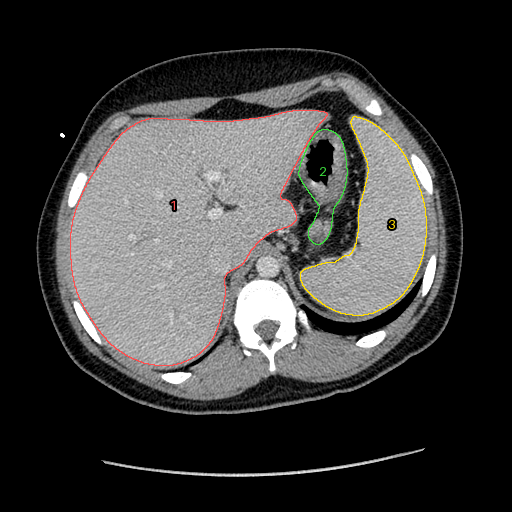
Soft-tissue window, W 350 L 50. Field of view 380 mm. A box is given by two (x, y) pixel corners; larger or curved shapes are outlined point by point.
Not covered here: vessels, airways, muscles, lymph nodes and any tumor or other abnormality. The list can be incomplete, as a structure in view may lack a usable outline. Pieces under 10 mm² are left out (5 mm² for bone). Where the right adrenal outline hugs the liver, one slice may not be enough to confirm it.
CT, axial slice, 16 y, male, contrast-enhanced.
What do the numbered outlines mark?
1: liver
2: stomach
3: spleen
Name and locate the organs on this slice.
- Liver: outline (292, 110) (327, 113) (307, 142) (280, 194) (282, 199) (291, 203) (296, 220) (267, 234) (241, 265) (226, 274) (223, 308) (212, 340) (196, 356) (173, 365) (143, 363) (116, 349) (100, 333) (80, 302) (70, 259) (70, 232) (76, 206) (86, 183) (108, 149) (127, 128) (148, 118) (232, 121)
- Spinal canal: outline (266, 320) (271, 320) (277, 324) (276, 332) (271, 337) (262, 337) (256, 331) (256, 327) (261, 322)
- Stomach: outline (321, 129) (331, 130) (340, 137) (345, 152) (347, 175) (343, 193) (333, 209) (329, 234) (322, 243) (315, 244) (308, 237) (308, 228) (319, 206) (302, 183) (298, 171) (310, 140)
- Spleen: outline (353, 116) (378, 126) (401, 149) (421, 191) (426, 216) (423, 255) (411, 283) (393, 303) (363, 315) (340, 313) (325, 306) (304, 288) (300, 280) (303, 269) (334, 262) (348, 255) (356, 242) (358, 209) (368, 168) (350, 123)
- Left lung: outline (412, 292) (414, 294) (412, 299) (394, 319) (378, 327) (368, 329) (366, 331) (360, 331) (357, 333) (335, 333) (332, 331) (327, 331) (317, 325) (308, 316) (307, 313) (308, 311) (311, 311) (318, 316) (333, 322) (341, 322) (343, 324) (357, 324) (359, 322) (366, 322) (381, 316) (400, 303)
- Bones: outline (80, 173) (83, 173) (86, 176) (86, 179) (76, 202) (71, 206) (68, 203) (69, 194) (74, 181); outline (75, 302) (77, 302) (81, 306) (95, 328) (100, 340) (99, 342) (96, 341) (82, 325) (74, 308); outline (173, 372) (184, 372) (189, 373) (190, 375) (182, 382) (177, 384) (167, 381) (162, 377) (166, 373); outline (255, 280) (267, 280) (279, 285) (295, 309) (294, 328) (296, 333) (291, 341) (275, 351) (273, 355) (275, 368) (273, 370) (270, 369) (268, 357) (260, 349) (244, 344) (234, 322) (238, 296) (247, 284) with a hole (263, 318) (280, 322) (276, 332) (276, 336) (280, 340) (275, 342) (270, 349) (264, 344) (258, 344) (260, 338) (252, 327); (244, 350)-(250, 355); (292, 344)-(295, 348); (298, 311)-(307, 325); outline (379, 331) (383, 331) (385, 335) (382, 340) (374, 346) (362, 347) (357, 345) (357, 342) (363, 337); (366, 100)-(380, 114); outline (413, 155) (416, 156) (422, 162) (430, 176) (431, 192) (429, 192) (422, 185) (415, 172) (411, 161); outline (432, 256) (435, 258) (434, 276) (429, 289) (425, 294) (423, 294) (423, 277) (428, 262)
- Skin surface: outline (248, 48) (309, 48) (347, 56) (365, 67) (427, 130) (449, 165) (461, 209) (463, 249) (455, 300) (445, 327) (429, 346) (357, 389) (247, 413) (192, 415) (165, 411) (128, 399) (105, 386) (83, 371) (64, 348) (40, 286) (36, 259) (40, 217) (52, 184) (86, 117) (111, 88) (144, 68) (172, 58)